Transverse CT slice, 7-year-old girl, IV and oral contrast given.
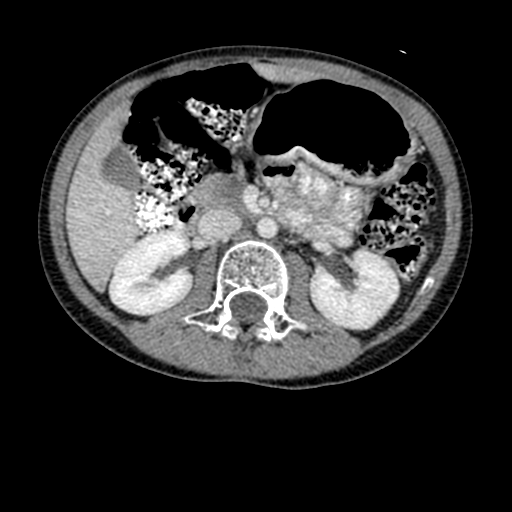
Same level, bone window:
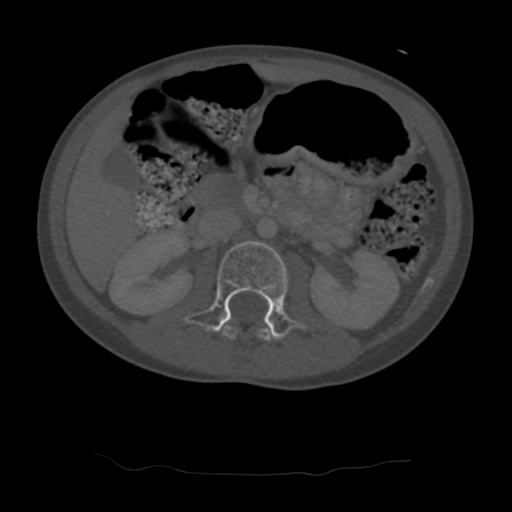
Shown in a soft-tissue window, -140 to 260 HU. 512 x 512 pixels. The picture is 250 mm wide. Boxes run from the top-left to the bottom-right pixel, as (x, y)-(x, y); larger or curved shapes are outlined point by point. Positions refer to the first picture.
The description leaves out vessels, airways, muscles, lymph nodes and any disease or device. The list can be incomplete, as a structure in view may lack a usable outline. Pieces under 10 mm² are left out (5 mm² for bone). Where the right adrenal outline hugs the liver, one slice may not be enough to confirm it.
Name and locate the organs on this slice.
[{"structure": "spinal canal", "location": ["(230, 292)-(265, 322)"]},
{"structure": "liver", "location": ["outline (120, 101) (126, 101) (130, 109) (119, 138) (104, 155) (99, 171) (118, 186) (133, 208) (135, 230) (128, 246) (113, 264) (105, 291) (101, 293) (88, 282) (72, 256) (65, 230) (65, 210) (84, 144)", "(250, 62)-(323, 82)"]},
{"structure": "gallbladder", "location": ["(103, 144)-(138, 186)"]},
{"structure": "stomach", "location": ["outline (317, 80) (348, 82) (369, 88) (387, 98) (404, 114) (411, 125) (414, 141) (410, 157) (399, 172) (385, 178) (361, 177) (316, 161) (303, 149) (279, 155) (254, 153) (252, 137) (266, 104) (304, 83)"]},
{"structure": "pancreas", "location": ["(200, 174)-(247, 215)"]},
{"structure": "duodenum", "location": ["(177, 200)-(201, 229)"]},
{"structure": "small intestine", "location": ["outline (295, 160) (340, 182) (368, 189) (365, 211) (350, 246) (333, 254) (326, 253) (294, 233) (275, 215) (273, 197) (263, 177) (264, 169)"]},
{"structure": "large intestine", "location": ["outline (230, 64) (247, 65) (270, 88) (252, 124) (247, 148) (226, 165) (200, 167) (194, 171) (181, 190) (173, 222) (140, 233) (134, 196) (142, 180) (142, 172) (123, 139) (135, 94) (147, 86) (186, 72)", "outline (424, 150) (431, 156) (439, 175) (441, 228) (433, 257) (411, 288) (382, 253) (357, 245) (354, 238) (376, 187) (403, 173) (412, 159)"]},
{"structure": "right kidney", "location": ["outline (166, 229) (180, 233) (187, 246) (180, 253) (161, 262) (152, 275) (154, 278) (166, 278) (182, 267) (190, 275) (190, 290) (181, 299) (155, 315) (143, 316) (122, 309) (110, 295) (110, 285) (118, 260) (137, 241)"]},
{"structure": "left kidney", "location": ["outline (363, 247) (378, 254) (393, 268) (400, 290) (390, 310) (381, 320) (359, 330) (331, 320) (316, 307) (311, 295) (311, 281) (313, 269) (321, 268) (329, 272) (348, 291) (353, 292) (358, 286) (358, 281) (351, 258)"]},
{"structure": "bones", "location": ["outline (242, 242) (265, 244) (279, 255) (287, 274) (283, 310) (304, 327) (292, 327) (279, 339) (272, 337) (266, 340) (260, 337) (258, 330) (267, 327) (263, 320) (267, 301) (250, 290) (233, 295) (229, 301) (231, 318) (226, 323) (236, 330) (233, 338) (220, 330) (207, 330) (204, 325) (193, 325) (184, 319) (207, 310) (214, 302) (222, 260) (232, 247)"]},
{"structure": "skin surface", "location": ["outline (237, 45) (309, 49) (377, 70) (422, 97) (441, 118) (455, 143) (467, 177) (472, 210) (471, 245) (461, 283) (449, 307) (428, 335) (404, 356) (369, 375) (322, 387) (281, 389) (238, 382) (192, 381) (157, 373) (116, 355) (91, 338) (66, 313) (48, 283) (38, 246) (40, 191) (50, 156) (72, 119) (100, 91) (136, 69) (195, 50)"]}]